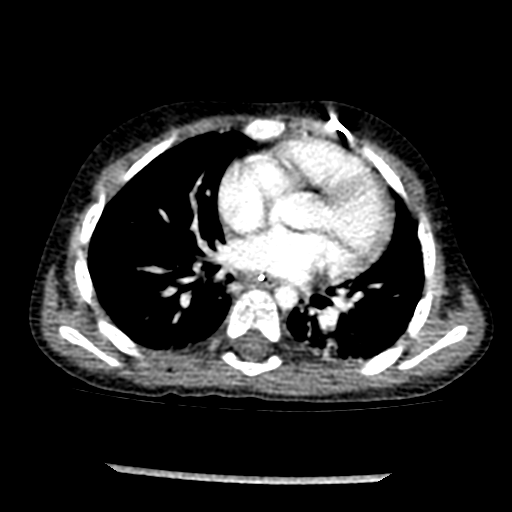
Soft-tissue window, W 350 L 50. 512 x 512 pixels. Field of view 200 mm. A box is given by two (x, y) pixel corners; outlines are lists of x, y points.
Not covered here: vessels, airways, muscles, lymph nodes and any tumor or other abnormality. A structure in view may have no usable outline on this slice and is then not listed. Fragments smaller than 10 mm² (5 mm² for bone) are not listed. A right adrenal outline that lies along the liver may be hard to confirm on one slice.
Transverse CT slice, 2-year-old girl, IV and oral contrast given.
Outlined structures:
| Organ or tissue | Where |
|---|---|
| Right lung | outline (210, 132) (238, 132) (251, 141) (228, 163) (217, 185) (215, 205) (223, 236) (221, 239) (216, 237) (211, 245) (201, 233) (197, 195) (204, 181) (202, 172) (187, 193) (192, 215) (188, 229) (195, 238) (199, 253) (193, 255) (190, 273) (174, 278) (157, 294) (161, 298) (177, 295) (178, 308) (171, 318) (172, 324) (180, 320) (192, 300) (192, 291) (181, 291) (181, 287) (197, 281) (218, 285) (227, 296) (229, 306) (221, 322) (207, 336) (184, 345) (173, 342) (159, 348) (152, 347) (132, 339) (100, 301) (88, 266) (92, 235) (106, 206) (141, 170) (186, 140) with a hole (150, 264) (161, 265) (171, 271) (159, 276) (136, 269); 30.2 cm² |
| Heart | outline (297, 136) (326, 139) (356, 155) (383, 182) (393, 202) (391, 235) (379, 257) (360, 273) (325, 288) (298, 285) (263, 269) (238, 268) (228, 255) (218, 212) (220, 182) (231, 163); 31.8 cm² |
| Spinal canal | (232, 329)-(271, 360) |
| Esophagus | (253, 272)-(272, 286) |
| Left lung | (288, 312)-(306, 336); (312, 295)-(328, 307); outline (399, 202) (415, 226) (415, 237) (419, 244) (423, 271) (419, 298) (405, 328) (389, 345) (378, 348) (367, 346) (356, 338) (354, 329) (348, 332) (350, 341) (346, 342) (339, 330) (340, 324) (346, 323) (351, 318) (350, 314) (358, 311) (357, 304) (367, 291) (380, 290) (386, 283) (363, 282) (360, 277) (379, 261) (390, 246); 9.7 cm² |
| Bones | outline (62, 326) (67, 326) (77, 331) (101, 352) (115, 359) (118, 364) (111, 365) (82, 345) (73, 343) (63, 337) (60, 332) (60, 327); (75, 253)-(91, 301); (79, 194)-(103, 242); (99, 321)-(136, 355); outline (172, 137) (173, 139) (164, 150) (157, 154) (129, 178) (123, 179) (121, 177) (154, 146) (161, 144); (223, 353)-(280, 375); (228, 290)-(279, 341); (247, 120)-(283, 138); outline (365, 148) (367, 148) (378, 156) (398, 177) (405, 194) (404, 196) (387, 181) (374, 163) (367, 156) (364, 156) (362, 154); (362, 345)-(401, 375); outline (457, 326) (465, 326) (466, 328) (465, 335) (461, 339) (437, 349) (410, 367) (405, 369) (400, 368) (400, 365) (402, 363) (414, 358) (424, 350) (434, 345) (440, 339) (443, 338) (449, 331) (451, 331); (409, 292)-(435, 336); (418, 222)-(435, 279) |
| Skin surface | outline (186, 100) (321, 100) (364, 110) (398, 130) (419, 151) (435, 176) (461, 250) (489, 305) (493, 329) (489, 344) (479, 360) (448, 385) (426, 395) (397, 401) (341, 405) (270, 403) (218, 397) (134, 397) (88, 385) (55, 365) (42, 352) (32, 334) (30, 296) (44, 245) (68, 187) (92, 149) (119, 124) (157, 106) |